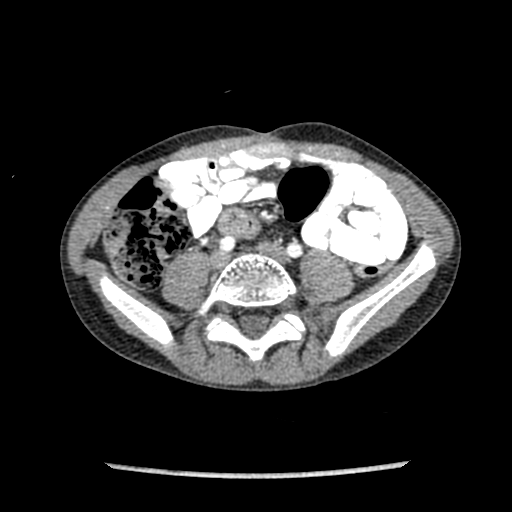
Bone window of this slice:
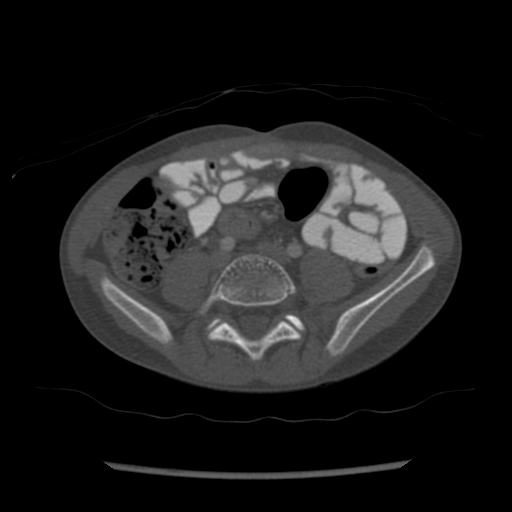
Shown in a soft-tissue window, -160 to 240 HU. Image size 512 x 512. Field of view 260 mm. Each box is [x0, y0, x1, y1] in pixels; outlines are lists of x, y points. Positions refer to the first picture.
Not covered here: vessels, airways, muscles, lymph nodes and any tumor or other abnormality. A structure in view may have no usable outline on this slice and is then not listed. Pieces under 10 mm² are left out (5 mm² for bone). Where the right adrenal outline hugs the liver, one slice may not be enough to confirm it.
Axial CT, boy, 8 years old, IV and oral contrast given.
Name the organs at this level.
Large intestine and small intestine.
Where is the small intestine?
Outline 260,143 284,144 293,150 362,166 374,172 390,189 405,217 406,236 401,254 386,261 358,260 306,242 302,229 323,208 339,176 331,165 309,158 291,163 277,175 270,199 223,205 216,212 203,241 197,241 190,220 164,179 161,167 170,161 216,156; 36.3 cm².
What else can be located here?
- Large intestine: outline 153,169 185,216 191,240 186,249 165,267 158,285 146,288 123,280 112,270 103,253 100,237 116,203 138,178; [216, 207, 258, 240]; [277, 163, 332, 223]; [354, 263, 391, 281]; 28.7 cm²
- Bones: outline 105,277 129,296 160,316 169,330 171,339 167,343 162,343 151,337 115,306 105,296 102,290 100,283; outline 249,254 263,256 280,265 294,285 295,291 288,293 277,303 265,305 238,305 218,298 213,300 202,313 202,306 210,295 210,288 220,277 220,271 225,266 225,269 229,270 229,264 235,258; outline 286,314 297,316 303,324 304,329 300,332 301,337 299,339 284,339 271,344 263,352 260,359 251,359 250,356 235,343 224,340 211,340 207,336 210,331 208,325 215,318 219,318 221,321 228,323 242,337 250,341 257,341 275,327 279,321 283,320 286,322 287,320 284,317; outline 423,244 431,250 435,262 434,266 385,302 365,322 342,352 331,355 326,345 334,333 337,321 342,313 382,288 389,286 413,263 415,255
- Skin surface: outline 300,122 330,124 379,148 422,180 451,212 460,237 459,263 445,301 427,324 400,349 368,369 336,381 278,392 240,392 195,385 134,363 101,343 77,315 64,284 60,262 64,228 84,194 125,159 180,132 210,125 268,130